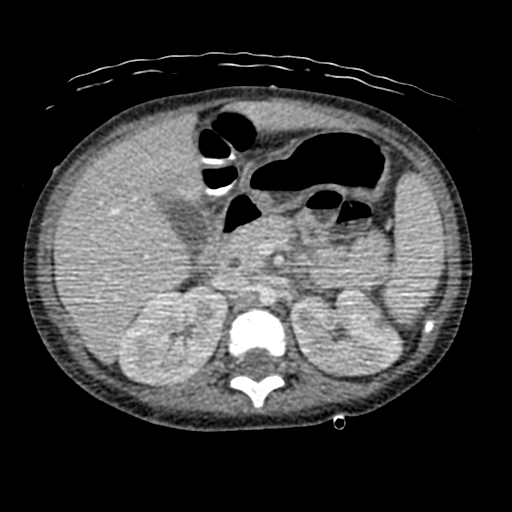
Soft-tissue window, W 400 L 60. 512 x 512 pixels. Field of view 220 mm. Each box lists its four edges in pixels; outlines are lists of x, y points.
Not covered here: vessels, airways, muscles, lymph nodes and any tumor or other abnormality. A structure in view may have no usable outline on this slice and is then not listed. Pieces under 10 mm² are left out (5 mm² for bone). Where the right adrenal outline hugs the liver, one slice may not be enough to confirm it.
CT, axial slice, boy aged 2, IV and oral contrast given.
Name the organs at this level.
Liver, right kidney, gallbladder, large intestine, duodenum, pancreas, stomach, spinal canal, left kidney, small intestine and spleen.
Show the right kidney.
Outline (197, 286) (209, 287) (227, 301) (219, 339) (206, 363) (190, 377) (169, 386) (141, 383) (127, 377) (119, 362) (120, 342) (144, 307) (162, 292) (181, 293); 14.6 cm².
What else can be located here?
Liver: outline (192, 112) (197, 115) (197, 120) (190, 143) (199, 173) (200, 197) (195, 201) (175, 188) (155, 191) (150, 196) (155, 209) (187, 251) (189, 276) (179, 287) (159, 291) (147, 300) (123, 330) (115, 360) (104, 364) (87, 347) (58, 294) (53, 269) (53, 243) (60, 214) (79, 177) (97, 160) (149, 126); outline (240, 101) (267, 101) (300, 106) (343, 120) (347, 125) (308, 127) (278, 133) (265, 133) (244, 112) (238, 109) (221, 110) (225, 106); 45.3 cm²
Gallbladder: outline (165, 190) (176, 190) (184, 194) (199, 208) (208, 224) (208, 236) (204, 240) (198, 243) (184, 242) (174, 232) (157, 209) (152, 199) (155, 193); 3.5 cm²
Large intestine: outline (227, 111) (240, 112) (252, 120) (258, 130) (258, 142) (253, 149) (237, 158) (240, 176) (234, 187) (224, 195) (209, 196) (204, 193) (202, 187) (201, 171) (193, 138) (199, 124) (206, 116); 7.3 cm²
Duodenum: outline (241, 190) (245, 190) (251, 195) (263, 211) (264, 216) (242, 227) (217, 254) (214, 265) (202, 265) (199, 262) (199, 255) (218, 227) (220, 216) (226, 202) (234, 193); 3.6 cm²
Pancreas: outline (274, 214) (283, 216) (291, 221) (293, 224) (293, 234) (286, 239) (266, 240) (262, 242) (257, 248) (260, 254) (259, 260) (251, 272) (246, 274) (224, 272) (219, 265) (218, 257) (234, 237) (244, 228); outline (376, 229) (383, 234) (393, 248) (393, 268) (387, 281) (373, 285) (333, 288) (320, 287) (314, 283) (309, 274) (309, 259) (314, 252) (321, 248) (350, 246) (360, 236); 11.1 cm²
Stomach: outline (338, 129) (363, 132) (386, 149) (391, 169) (379, 196) (363, 197) (323, 185) (310, 190) (290, 209) (269, 211) (240, 185) (244, 167) (252, 160) (308, 134); 15.3 cm²
Spinal canal: outline (252, 349) (263, 349) (271, 362) (271, 369) (262, 379) (253, 379) (246, 375) (241, 369) (242, 358) (248, 351)
Left kidney: outline (345, 289) (364, 294) (401, 339) (402, 348) (397, 360) (375, 373) (359, 376) (326, 373) (304, 356) (297, 343) (290, 322) (290, 312) (297, 299) (305, 295) (316, 296) (334, 309) (339, 293); 13.4 cm²
Small intestine: outline (322, 187) (331, 187) (369, 201) (374, 207) (374, 217) (370, 227) (358, 235) (331, 239) (321, 245) (304, 244) (296, 229) (295, 218) (308, 194); 6.4 cm²
Spleen: outline (409, 172) (420, 175) (435, 198) (442, 224) (444, 261) (427, 304) (416, 318) (404, 324) (389, 310) (385, 293) (395, 267) (396, 190) (400, 178); 11.7 cm²
Bones: outline (252, 310) (264, 311) (279, 321) (284, 335) (284, 349) (280, 355) (273, 355) (265, 347) (258, 346) (251, 347) (237, 355) (230, 351) (230, 331) (233, 322) (242, 314); outline (273, 375) (279, 376) (282, 379) (283, 384) (270, 390) (263, 398) (261, 405) (258, 407) (254, 405) (253, 400) (248, 394) (241, 389) (235, 388) (231, 385) (231, 381) (238, 376) (247, 377) (258, 383) (265, 378); left=426, top=323, right=431, bottom=329
Skin surface: outline (247, 84) (316, 90) (367, 102) (401, 120) (430, 146) (457, 188) (469, 229) (472, 273) (465, 309) (451, 345) (435, 367) (403, 394) (367, 413) (314, 425) (277, 429) (193, 431) (158, 425) (122, 412) (86, 392) (60, 368) (46, 349) (33, 322) (24, 287) (23, 255) (29, 221) (36, 201) (57, 165) (84, 137) (109, 118) (136, 104) (162, 96)